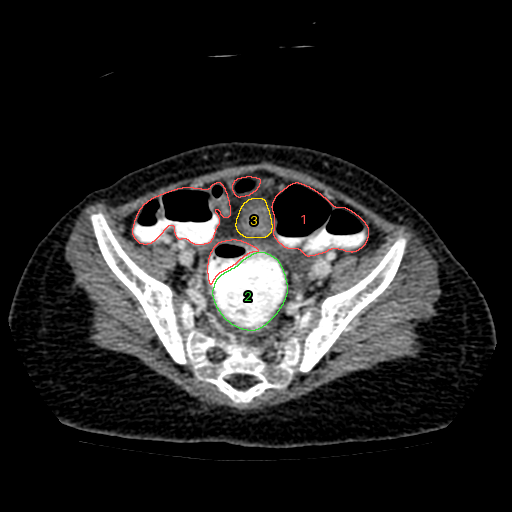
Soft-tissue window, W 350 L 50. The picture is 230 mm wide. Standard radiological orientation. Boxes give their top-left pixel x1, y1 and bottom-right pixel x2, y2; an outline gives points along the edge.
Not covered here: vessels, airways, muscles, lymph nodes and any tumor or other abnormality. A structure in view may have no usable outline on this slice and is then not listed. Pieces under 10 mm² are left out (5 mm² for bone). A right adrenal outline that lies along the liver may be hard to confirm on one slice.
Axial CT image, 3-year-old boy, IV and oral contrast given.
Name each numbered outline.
1: large intestine
2: rectum
3: urinary bladder
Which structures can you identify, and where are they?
[{"structure": "large intestine", "location": ["outline [216, 182, 220, 182, 225, 188, 230, 215, 223, 217, 217, 209, 215, 210, 219, 224, 210, 242, 194, 244, 185, 238, 178, 239, 172, 225, 151, 243, 139, 243, 134, 238, 132, 234, 134, 220, 139, 209, 148, 200, 182, 187, 207, 189]", "outline [231, 239, 246, 242, 256, 247, 258, 251, 248, 253, 235, 264, 220, 272, 210, 284, 207, 273, 207, 264, 210, 252, 218, 242]", "x1=232 y1=176 x2=260 y2=197", "outline [295, 182, 314, 189, 334, 206, 345, 207, 358, 215, 368, 227, 365, 244, 352, 252, 332, 248, 307, 256, 297, 248, 287, 248, 279, 243, 273, 235, 272, 202, 280, 191]"]},
{"structure": "urinary bladder", "location": ["x1=235 y1=198 x2=272 y2=237"]},
{"structure": "rectum", "location": ["outline [256, 252, 265, 252, 278, 260, 285, 274, 287, 293, 277, 313, 265, 325, 255, 330, 247, 330, 231, 324, 223, 317, 216, 307, 212, 290, 221, 274]"]},
{"structure": "skeleton", "location": ["outline [98, 214, 103, 217, 125, 254, 143, 272, 169, 288, 176, 331, 181, 339, 184, 353, 184, 363, 179, 363, 172, 357, 139, 300, 105, 260, 92, 221, 92, 216]", "outline [185, 304, 192, 312, 191, 320, 205, 341, 213, 336, 226, 340, 236, 348, 257, 347, 263, 340, 282, 334, 297, 321, 298, 316, 308, 312, 310, 322, 299, 342, 297, 361, 289, 366, 294, 371, 294, 377, 278, 387, 265, 388, 248, 401, 231, 398, 193, 368, 186, 347, 188, 327, 182, 316] with a hole [211, 345, 232, 355, 217, 367, 207, 359, 205, 353, 205, 349] with a hole [269, 347, 273, 347, 276, 353, 267, 363, 263, 355] with a hole [235, 370, 253, 373, 263, 382, 246, 392, 238, 392, 222, 379, 224, 375]", "outline [400, 240, 404, 241, 403, 251, 391, 281, 381, 293, 348, 322, 311, 368, 302, 371, 300, 367, 304, 351, 307, 348, 306, 339, 319, 326, 324, 301, 348, 290, 368, 276, 392, 246]"]},
{"structure": "outer skin contour", "location": ["outline [230, 141, 312, 148, 365, 169, 415, 207, 468, 272, 491, 313, 494, 342, 475, 386, 444, 425, 428, 433, 396, 440, 279, 450, 208, 443, 150, 442, 97, 435, 72, 427, 51, 408, 26, 367, 10, 320, 16, 287, 38, 244, 66, 212, 96, 190, 178, 152]"]}]